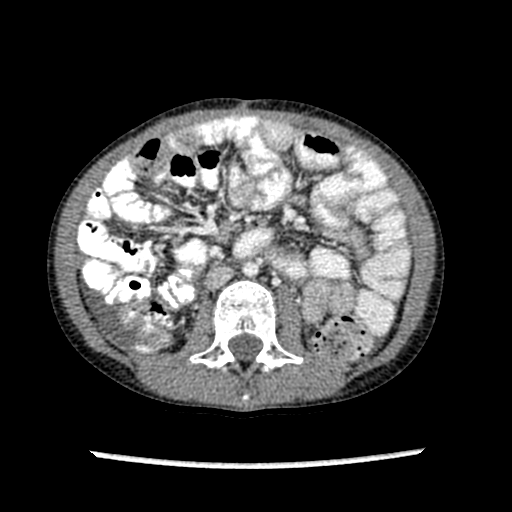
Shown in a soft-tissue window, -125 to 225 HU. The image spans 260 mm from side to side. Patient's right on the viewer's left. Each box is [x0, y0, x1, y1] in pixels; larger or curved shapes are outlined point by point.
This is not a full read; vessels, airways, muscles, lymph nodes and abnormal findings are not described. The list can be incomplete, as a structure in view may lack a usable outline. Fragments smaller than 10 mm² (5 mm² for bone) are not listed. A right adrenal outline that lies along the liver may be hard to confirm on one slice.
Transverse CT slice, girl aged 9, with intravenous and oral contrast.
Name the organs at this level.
Small bowel and large bowel.
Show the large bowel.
At [117, 298, 173, 353]; [130, 135, 166, 177]; [311, 313, 373, 364].
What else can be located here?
Small bowel: outline 126,156 137,178 133,182 134,190 145,200 166,207 174,215 160,223 139,225 126,223 112,214 105,226 114,236 134,244 148,240 154,243 159,254 155,285 171,272 175,262 172,251 176,246 195,237 203,239 207,245 204,275 191,302 181,309 172,311 156,295 109,304 92,290 82,275 84,258 77,245 80,219 96,189; outline 244,115 288,121 339,138 367,152 388,177 407,223 411,264 405,290 384,337 376,337 361,317 352,311 338,310 307,324 302,315 302,292 294,283 261,255 234,256 236,240 244,230 253,226 273,228 281,238 310,253 323,237 309,217 307,203 301,208 294,203 285,203 267,212 255,212 229,205 226,187 221,180 214,190 203,187 190,189 170,181 158,185 152,182 167,156 168,134 200,122 with a hole 290,145 294,146 296,164 300,169 331,171 314,184 309,198 292,192 293,178 279,156
Bone: outline 241,281 253,282 269,292 274,309 276,340 283,350 302,358 300,363 287,362 265,370 265,364 256,360 263,342 260,337 247,331 233,335 228,340 227,347 234,358 232,361 219,367 191,361 190,357 195,352 205,352 214,342 214,317 221,293 227,287
Body surface (skin): outline 217,97 292,100 338,114 391,147 425,188 435,209 443,240 444,269 439,307 418,354 395,377 373,391 339,403 293,409 225,411 171,405 134,393 107,377 79,354 62,331 48,289 47,249 52,220 67,188 97,153 122,134 168,109